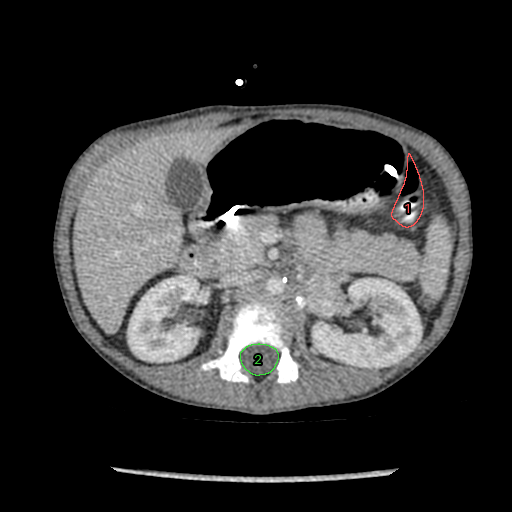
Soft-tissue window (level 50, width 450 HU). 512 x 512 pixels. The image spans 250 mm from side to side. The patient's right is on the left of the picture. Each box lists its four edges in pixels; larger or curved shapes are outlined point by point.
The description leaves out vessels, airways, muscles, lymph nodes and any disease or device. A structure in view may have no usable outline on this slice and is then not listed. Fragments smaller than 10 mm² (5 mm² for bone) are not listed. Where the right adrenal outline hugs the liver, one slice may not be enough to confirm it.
Pediatric CT, axial slice, 6 y, male, with intravenous and oral contrast.
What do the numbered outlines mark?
1: large intestine
2: spinal canal
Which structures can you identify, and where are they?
Spinal canal: left=240, top=343, right=278, bottom=375
Liver: outline (231, 124) (238, 127) (219, 141) (203, 160) (178, 153) (166, 164) (161, 177) (162, 192) (177, 212) (182, 234) (177, 259) (138, 286) (127, 302) (117, 329) (108, 333) (95, 320) (84, 301) (74, 262) (74, 226) (80, 196) (88, 178) (107, 158) (137, 142)
Gallbladder: left=165, top=155, right=201, bottom=211
Spleen: left=420, top=214, right=452, bottom=301
Stomach: outline (271, 116) (296, 116) (356, 126) (399, 140) (405, 148) (405, 165) (392, 202) (379, 209) (331, 205) (277, 209) (235, 219) (215, 242) (195, 240) (190, 233) (189, 215) (204, 192) (202, 169) (206, 160) (227, 140) (254, 122)
Pancreas: outline (260, 216) (274, 216) (277, 219) (275, 227) (266, 229) (259, 234) (262, 249) (260, 262) (253, 267) (237, 270) (231, 270) (219, 265) (211, 256) (210, 248) (219, 243) (238, 222); outline (347, 230) (370, 231) (412, 243) (421, 259) (417, 275) (410, 280) (402, 280) (369, 271) (354, 270) (343, 273) (320, 269) (316, 262) (326, 242) (337, 232)
Duodenum: left=178, top=247, right=213, bottom=275
Small intestine: left=293, top=213, right=325, bottom=261
Large intestine: outline (408, 153) (410, 154) (415, 164) (421, 181) (423, 189) (423, 208) (417, 221) (413, 225) (405, 227) (392, 218) (391, 212) (404, 183)
Right kidney: outline (182, 275) (196, 279) (198, 294) (176, 311) (175, 319) (197, 329) (198, 344) (183, 357) (171, 362) (150, 362) (137, 357) (127, 343) (128, 326) (134, 310) (153, 286)
Left kidney: outline (363, 277) (380, 277) (394, 282) (408, 296) (421, 318) (417, 343) (394, 364) (366, 367) (345, 363) (323, 355) (312, 342) (315, 324) (342, 309) (348, 303) (350, 283)
Skeleton: outline (256, 306) (257, 309) (261, 311) (253, 322) (259, 325) (268, 323) (274, 324) (276, 328) (275, 333) (281, 343) (280, 345) (275, 346) (266, 341) (256, 341) (244, 346) (239, 351) (239, 371) (247, 377) (246, 381) (224, 379) (221, 377) (220, 370) (217, 367) (204, 369) (202, 367) (204, 364) (219, 359) (227, 350) (230, 337) (237, 325) (236, 319) (240, 313) (246, 308) (251, 310); left=277, top=348, right=297, bottom=383
Outer skin contour: outline (218, 104) (250, 107) (333, 104) (365, 110) (428, 134) (457, 165) (469, 193) (473, 234) (471, 268) (463, 298) (441, 342) (414, 369) (389, 387) (351, 403) (274, 415) (249, 415) (195, 407) (157, 395) (125, 377) (88, 344) (74, 325) (64, 303) (54, 265) (54, 226) (62, 188) (70, 169) (97, 138) (115, 128)